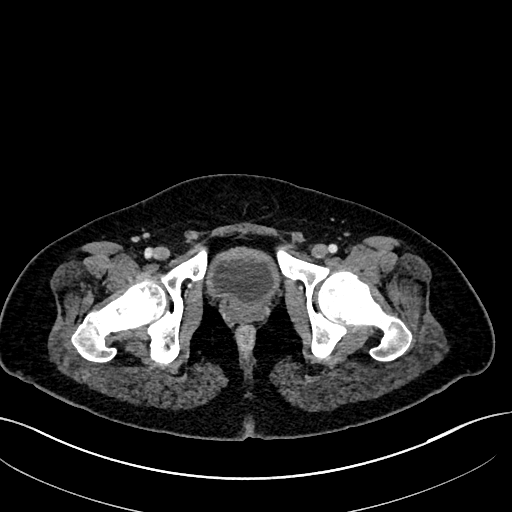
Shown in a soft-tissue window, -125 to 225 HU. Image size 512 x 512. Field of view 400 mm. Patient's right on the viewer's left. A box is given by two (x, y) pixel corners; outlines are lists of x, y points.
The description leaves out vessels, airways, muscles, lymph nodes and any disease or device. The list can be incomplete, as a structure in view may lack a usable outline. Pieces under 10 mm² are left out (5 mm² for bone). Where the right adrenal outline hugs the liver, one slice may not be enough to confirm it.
Axial CT image, boy aged 16, contrast given.
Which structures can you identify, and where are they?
| Label | Position |
|---|---|
| Right proximal femur | outline (140, 282) (154, 284) (164, 292) (165, 306) (161, 315) (154, 321) (106, 333) (103, 336) (104, 344) (108, 348) (116, 349) (115, 355) (109, 360) (93, 361) (82, 356) (75, 347) (72, 337) (86, 317) (112, 303) |
| Urinary bladder | outline (237, 247) (248, 247) (263, 252) (274, 262) (279, 274) (279, 282) (274, 295) (263, 307) (256, 310) (231, 306) (209, 294) (205, 288) (207, 271) (213, 259) (225, 250) |
| Rectum | (236, 327)-(254, 344) |
| Left proximal femur | outline (338, 272) (352, 273) (367, 286) (369, 295) (375, 304) (386, 315) (399, 320) (409, 332) (411, 339) (400, 355) (390, 360) (379, 360) (370, 354) (370, 350) (376, 348) (385, 335) (384, 330) (377, 324) (335, 323) (324, 315) (318, 297) (326, 280) |
| Other bones | outline (202, 250) (206, 253) (206, 268) (203, 277) (198, 280) (185, 277) (179, 287) (183, 309) (178, 329) (178, 354) (170, 362) (166, 364) (160, 363) (153, 359) (150, 354) (151, 336) (148, 333) (148, 328) (167, 312) (172, 313) (174, 310) (174, 302) (162, 282) (162, 278); outline (280, 250) (299, 260) (329, 270) (328, 274) (313, 287) (311, 305) (316, 313) (320, 313) (335, 324) (342, 325) (346, 332) (325, 357) (320, 358) (314, 355) (311, 350) (312, 325) (306, 306) (306, 286) (301, 279) (294, 280) (282, 272) (277, 257) (277, 253) |
| Skin surface | outline (213, 174) (250, 174) (290, 182) (366, 206) (430, 240) (457, 265) (489, 317) (495, 339) (489, 364) (482, 371) (457, 380) (424, 401) (374, 423) (301, 439) (252, 437) (240, 441) (187, 439) (121, 425) (69, 405) (1, 369) (1, 305) (20, 273) (41, 250) (97, 218) (186, 180) |